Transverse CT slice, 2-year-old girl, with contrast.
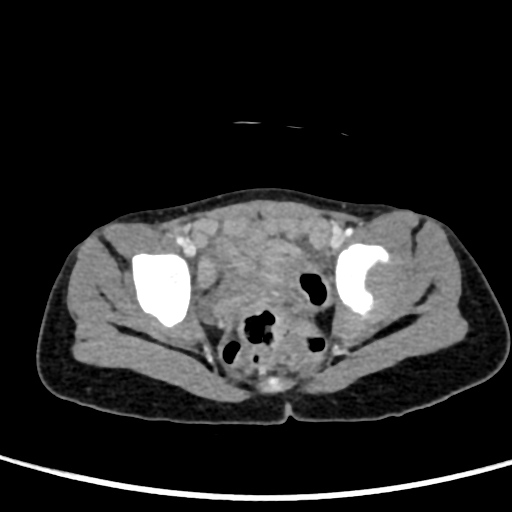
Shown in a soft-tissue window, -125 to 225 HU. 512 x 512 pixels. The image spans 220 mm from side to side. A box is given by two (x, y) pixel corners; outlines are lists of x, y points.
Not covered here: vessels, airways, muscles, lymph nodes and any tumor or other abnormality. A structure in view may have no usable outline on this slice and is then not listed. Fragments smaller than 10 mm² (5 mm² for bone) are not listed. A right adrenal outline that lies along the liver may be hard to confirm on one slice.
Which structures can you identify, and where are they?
The small intestine is at outline (255, 212) (291, 212) (325, 218) (331, 226) (331, 239) (325, 248) (287, 263) (278, 277) (278, 290) (270, 303) (245, 312) (228, 327) (216, 319) (216, 308) (221, 301) (238, 297) (244, 290) (228, 278) (219, 278) (208, 290) (198, 287) (198, 253) (192, 230) (204, 218) (226, 219). The urinary bladder is at (216, 280)-(241, 298). Rectum at outline (263, 308) (274, 308) (307, 322) (327, 337) (327, 354) (317, 369) (303, 373) (285, 365) (273, 364) (257, 367) (246, 375) (234, 376) (224, 368) (218, 355) (218, 345) (225, 340) (236, 339) (240, 320). Large intestine at outline (303, 258) (310, 260) (326, 276) (331, 285) (333, 295) (331, 303) (328, 306) (310, 315) (299, 317) (274, 306) (272, 301) (281, 291) (281, 277) (285, 270). The left proximal femur is at (373, 275)-(381, 283). The other bones are at outline (139, 254) (172, 254) (181, 258) (186, 264) (190, 285) (189, 301) (183, 318) (172, 326) (163, 324) (140, 305) (132, 266) (133, 257); outline (354, 244) (380, 246) (387, 254) (386, 261) (378, 259) (365, 273) (363, 281) (364, 289) (371, 295) (372, 303) (370, 308) (363, 314) (354, 311) (344, 303) (336, 284) (338, 258) (344, 250). Skin surface: outline (251, 188) (283, 188) (345, 201) (396, 206) (438, 220) (469, 251) (509, 316) (510, 360) (485, 381) (436, 405) (398, 417) (365, 422) (293, 422) (254, 427) (188, 425) (105, 413) (52, 393) (38, 371) (37, 340) (51, 288) (71, 251) (94, 230) (125, 214).